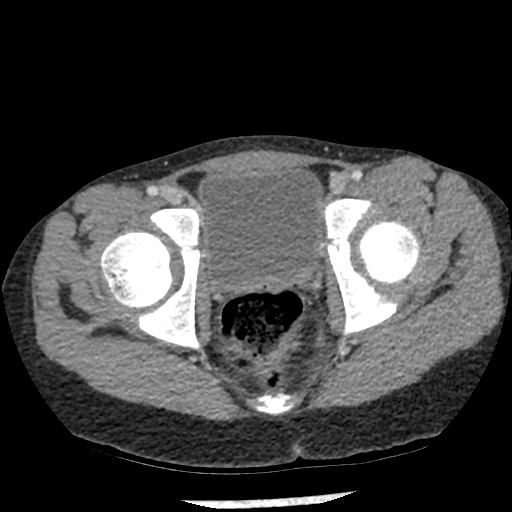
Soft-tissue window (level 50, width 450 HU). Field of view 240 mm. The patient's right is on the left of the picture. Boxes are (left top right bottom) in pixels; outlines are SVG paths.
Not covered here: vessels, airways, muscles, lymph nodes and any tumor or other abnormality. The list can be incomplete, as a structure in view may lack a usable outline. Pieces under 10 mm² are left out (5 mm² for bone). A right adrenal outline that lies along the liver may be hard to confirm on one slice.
CT, axial slice, 7 y, girl, contrast-enhanced.
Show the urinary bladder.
Outline M296 168L313 173L321 187V255L318 263L298 275L222 289L211 287L206 264L204 212L197 194L200 181L211 174Z.
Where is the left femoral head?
Outline M382 221H393L402 224L412 232L417 243L418 259L414 268L407 276L396 282H381L373 278L366 268L361 252L362 238L366 230Z.
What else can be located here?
Rectum: outline M271 289L299 292L306 299L310 312L305 354L293 378L277 391L260 389L240 374L224 349L216 326L217 310L225 300L245 292Z
Right femoral head: outline M129 232L153 235L164 246L169 256L171 283L167 291L157 301L142 307H128L119 303L101 267V257L106 247L117 237Z
Other bones: outline M171 208H190L197 213L199 219L197 243L191 247L200 253L194 297V333L198 343L196 348L160 339L139 326L140 316L153 312L163 305L180 289L183 282L185 267L182 248L150 217L155 212Z; (257 394 290 413); outline M343 199L367 200L370 203L347 236L349 260L353 270L385 301L396 304L395 311L389 317L372 326L348 333L344 331L346 313L342 293L327 250L333 239L327 236L325 219L326 207L336 200Z
Skin surface: outline M247 135L300 136L412 152L477 179L510 212V302L475 385L451 419L433 435L392 449L340 459L235 469L191 467L146 459L84 439L59 418L39 390L20 353L1 301V277L30 230L79 189L105 174L204 142Z